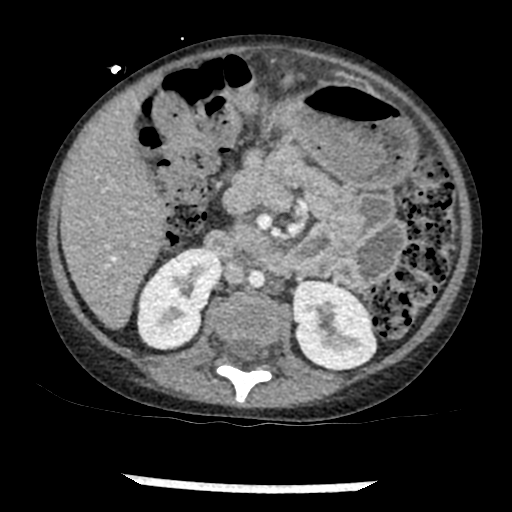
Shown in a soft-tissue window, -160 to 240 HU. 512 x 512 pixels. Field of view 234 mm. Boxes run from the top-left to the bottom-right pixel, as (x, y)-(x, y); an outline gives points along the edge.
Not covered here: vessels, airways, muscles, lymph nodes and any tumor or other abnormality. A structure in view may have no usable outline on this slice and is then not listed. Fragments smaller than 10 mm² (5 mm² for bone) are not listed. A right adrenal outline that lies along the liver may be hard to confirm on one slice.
Transverse CT slice, female aged 3, contrast-enhanced.
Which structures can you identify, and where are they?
The liver is at outline (146, 80) (152, 82) (133, 111) (130, 133) (137, 161) (161, 217) (163, 236) (135, 292) (126, 324) (112, 330) (90, 308) (70, 275) (60, 236) (60, 211) (70, 168) (82, 141) (114, 102); 32.9 cm². Small intestine: outline (228, 52) (241, 54) (251, 67) (259, 100) (257, 114) (248, 117) (225, 92) (216, 92) (197, 104) (195, 131) (184, 150) (165, 151) (143, 166) (132, 130) (133, 117) (142, 98) (174, 68); outline (277, 141) (291, 143) (318, 167) (356, 189) (393, 195) (395, 217) (403, 224) (404, 241) (387, 272) (356, 292) (330, 277) (298, 275) (288, 248) (319, 221) (299, 187) (293, 190) (294, 202) (290, 211) (273, 212) (259, 207) (235, 217) (224, 211) (222, 195) (231, 186) (225, 179) (227, 170) (231, 166) (240, 168) (248, 146); 45.4 cm². The right kidney is at outline (192, 248) (211, 251) (221, 263) (220, 277) (200, 311) (199, 328) (190, 340) (178, 347) (151, 347) (143, 342) (138, 333) (137, 308) (140, 295) (151, 277) (166, 262); 12.4 cm². The large intestine is at outline (217, 93) (226, 95) (241, 112) (243, 129) (227, 162) (209, 177) (212, 200) (204, 228) (187, 246) (166, 255) (162, 251) (164, 219) (150, 187) (148, 171) (162, 155) (183, 153) (190, 146) (197, 134) (195, 115) (199, 104); (275, 66)-(306, 91); outline (420, 150) (440, 157) (453, 176) (456, 192) (455, 253) (449, 275) (431, 303) (402, 338) (385, 343) (374, 332) (360, 293) (389, 274) (399, 261) (407, 234) (396, 207) (396, 194); 38.4 cm². Duodenum: outline (212, 229) (227, 232) (244, 250) (252, 254) (268, 254) (276, 250) (282, 250) (291, 261) (291, 273) (288, 276) (283, 277) (244, 265) (223, 261) (210, 247) (205, 246) (203, 243) (203, 237); 4.0 cm². The pancreas is at (229, 221)-(275, 253); 2.1 cm². Stomach: outline (326, 81) (344, 81) (372, 90) (392, 101) (405, 114) (415, 132) (416, 147) (407, 171) (398, 181) (382, 189) (354, 185) (318, 163) (287, 132) (270, 124) (269, 115) (274, 106); 22.3 cm². Left kidney: outline (307, 280) (334, 284) (348, 291) (361, 303) (376, 343) (375, 353) (370, 359) (350, 369) (334, 370) (318, 365) (305, 355) (296, 335) (298, 323) (294, 319) (294, 292) (300, 282); 12.1 cm². Bones: outline (222, 365) (231, 366) (243, 372) (250, 372) (260, 369) (268, 371) (271, 377) (266, 381) (259, 381) (254, 384) (248, 391) (243, 401) (238, 401) (236, 399) (236, 388) (232, 381) (228, 377) (218, 373) (217, 371) (217, 369). The skin surface is at outline (250, 34) (288, 35) (326, 42) (355, 52) (395, 75) (429, 106) (447, 128) (467, 163) (479, 200) (482, 236) (477, 276) (463, 315) (449, 339) (430, 363) (394, 395) (363, 411) (318, 424) (284, 425) (233, 417) (190, 415) (149, 407) (116, 393) (88, 373) (64, 344) (48, 310) (38, 272) (36, 228) (44, 182) (60, 146) (84, 113) (121, 76) (135, 69) (193, 44).